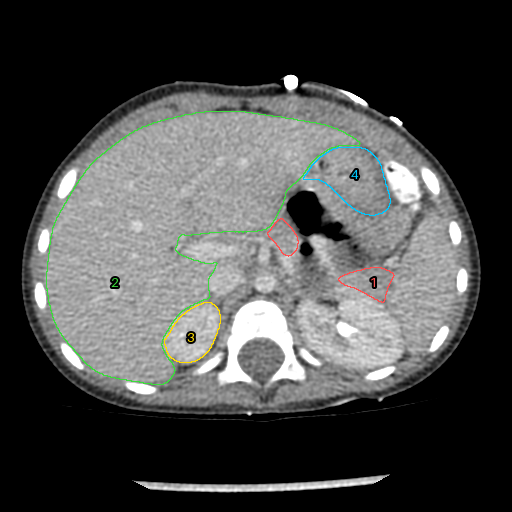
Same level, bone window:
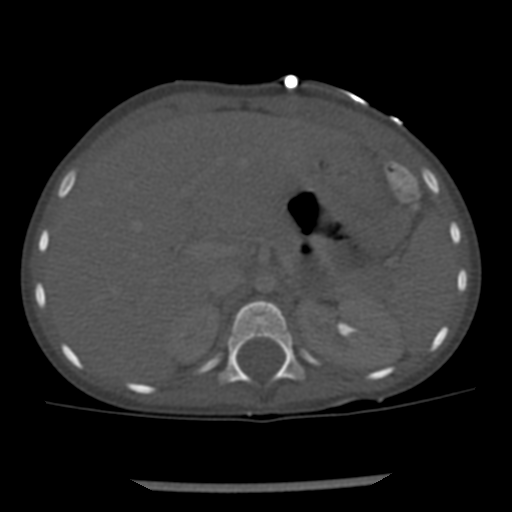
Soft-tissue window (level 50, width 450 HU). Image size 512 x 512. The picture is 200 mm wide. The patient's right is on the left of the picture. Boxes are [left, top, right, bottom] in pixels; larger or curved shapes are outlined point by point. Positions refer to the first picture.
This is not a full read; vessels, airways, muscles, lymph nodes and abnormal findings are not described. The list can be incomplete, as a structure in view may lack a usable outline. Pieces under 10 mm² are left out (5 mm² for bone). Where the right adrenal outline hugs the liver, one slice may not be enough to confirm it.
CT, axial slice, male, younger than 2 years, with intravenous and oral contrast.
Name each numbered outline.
1: pancreas
2: liver
3: right kidney
4: stomach
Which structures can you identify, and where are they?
- Liver: outline 204,111 245,111 316,122 337,128 360,143 332,147 319,155 286,191 275,219 266,229 182,234 175,248 180,254 205,263 217,263 208,279 210,296 183,310 163,337 161,344 173,364 173,375 163,384 103,375 82,360 53,320 46,290 52,227 80,177 108,148 142,126
- Right kidney: [164, 302, 220, 362]
- Spinal canal: [235, 338, 285, 380]
- Pancreas: [267, 218, 298, 256]; outline 370,267 381,267 389,270 394,275 387,288 385,299 383,302 378,301 353,287 344,285 338,280 338,278 344,274
- Small intestine: outline 301,181 322,182 347,206 367,216 378,216 396,209 407,210 413,220 411,231 383,263 346,271 332,283 300,287 292,281 284,264 284,258 292,256 298,249 299,239 284,218 282,208 288,190
- Left kidney: outline 344,299 372,302 394,317 404,345 400,359 375,369 351,370 320,356 304,341 295,316 296,305 301,300 311,300 337,308
- Stomach: outline 337,147 365,148 377,158 390,198 389,206 385,211 375,215 361,213 348,205 324,182 318,179 303,179 311,165 320,156
- Large intestine: [382, 156, 424, 213]
- Spleen: outline 430,206 437,207 445,216 455,251 457,274 454,301 422,352 410,356 406,353 400,323 386,307 386,298 408,246
- Bones: [34, 282, 46, 308]; [38, 229, 49, 252]; [57, 169, 76, 198]; [61, 343, 83, 369]; [126, 382, 155, 394]; [196, 353, 221, 373]; outline 256,301 275,304 280,309 292,336 293,354 304,371 302,379 280,378 272,381 272,377 284,361 284,352 272,339 254,337 241,346 236,357 239,366 251,381 220,382 218,375 226,368 228,361 227,339 232,332 231,327 242,307; [300, 348, 320, 365]; [366, 366, 394, 380]; [421, 168, 439, 194]; [429, 326, 448, 351]; [449, 221, 461, 244]; [456, 268, 467, 292]
- Skin surface: outline 178,81 243,86 275,83 290,90 304,82 326,84 337,88 354,102 387,116 437,159 469,215 477,241 480,281 477,302 466,331 452,353 432,373 382,399 356,399 310,411 191,414 143,411 103,401 77,387 56,368 30,326 22,295 24,243 40,197 60,163 110,111 142,92